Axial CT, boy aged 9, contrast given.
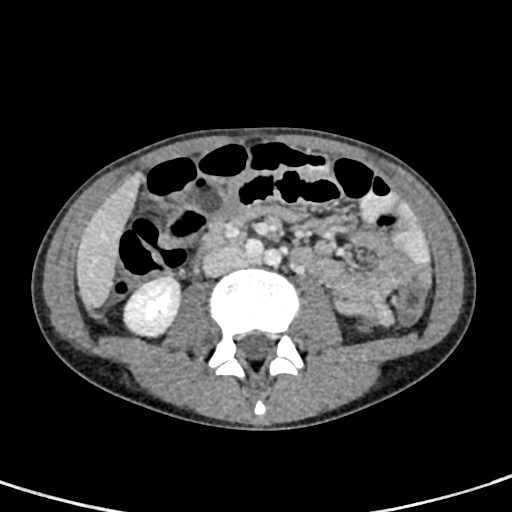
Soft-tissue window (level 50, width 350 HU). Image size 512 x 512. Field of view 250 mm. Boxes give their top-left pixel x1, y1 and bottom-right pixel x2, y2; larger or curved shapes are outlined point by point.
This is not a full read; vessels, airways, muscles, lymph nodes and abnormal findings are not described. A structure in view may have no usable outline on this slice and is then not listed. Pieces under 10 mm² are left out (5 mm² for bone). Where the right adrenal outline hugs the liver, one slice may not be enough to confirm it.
Structures:
Liver: outline [135, 173, 139, 173, 137, 191, 119, 233, 108, 294, 100, 305, 90, 307, 82, 297, 78, 282, 77, 260, 82, 236, 105, 201]
Large bowel: outline [141, 214, 154, 218, 159, 224, 158, 243, 166, 248, 183, 247, 188, 253, 188, 261, 174, 275, 158, 274, 150, 277, 120, 301, 106, 305, 114, 282, 122, 232]; x1=398 y1=280 x2=427 y2=325
Right kidney: outline [158, 276, 169, 276, 179, 284, 180, 299, 175, 317, 169, 327, 158, 335, 148, 336, 134, 333, 129, 329, 124, 319, 125, 307, 138, 289]
Small bowel: outline [266, 140, 311, 153, 359, 160, 379, 172, 408, 203, 427, 240, 431, 281, 427, 285, 405, 281, 387, 294, 386, 303, 395, 317, 392, 325, 383, 326, 366, 317, 337, 311, 326, 287, 289, 257, 292, 249, 306, 247, 320, 257, 338, 262, 353, 274, 369, 272, 378, 253, 350, 241, 362, 222, 358, 205, 351, 199, 341, 198, 321, 205, 294, 205, 293, 211, 310, 216, 299, 223, 291, 223, 275, 215, 265, 215, 242, 226, 221, 219, 208, 227, 195, 247, 164, 245, 160, 241, 160, 221, 145, 213, 142, 207, 146, 171, 151, 164, 198, 154, 228, 143]
Duodenum: x1=194 y1=248 x2=208 y2=264
Left kidney: x1=356 y1=319 x2=373 y2=332
Bone: outline [239, 270, 259, 270, 281, 276, 295, 291, 298, 306, 283, 331, 272, 333, 253, 328, 234, 334, 231, 337, 235, 346, 233, 357, 243, 375, 217, 374, 219, 367, 212, 367, 209, 362, 223, 339, 223, 333, 212, 316, 211, 298, 217, 284, 225, 276]; x1=255 y1=401 x2=265 y2=414; x1=270 y1=336 x2=302 y2=375
Body surface (skin): outline [242, 128, 320, 130, 369, 144, 407, 164, 441, 197, 459, 225, 471, 253, 475, 270, 475, 301, 461, 340, 428, 375, 391, 397, 324, 423, 282, 430, 242, 430, 186, 421, 122, 399, 78, 375, 53, 351, 34, 313, 32, 270, 46, 231, 69, 197, 106, 165, 153, 143, 193, 131]